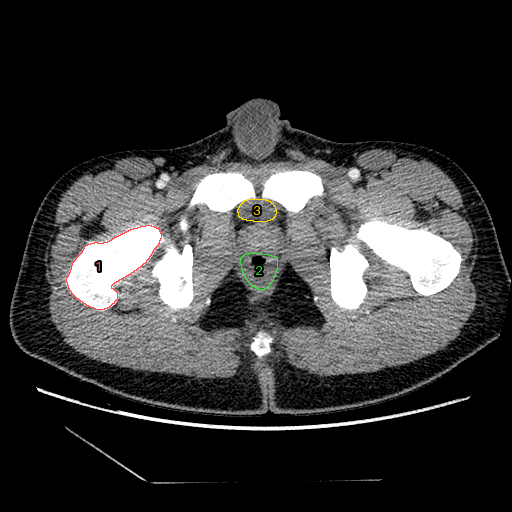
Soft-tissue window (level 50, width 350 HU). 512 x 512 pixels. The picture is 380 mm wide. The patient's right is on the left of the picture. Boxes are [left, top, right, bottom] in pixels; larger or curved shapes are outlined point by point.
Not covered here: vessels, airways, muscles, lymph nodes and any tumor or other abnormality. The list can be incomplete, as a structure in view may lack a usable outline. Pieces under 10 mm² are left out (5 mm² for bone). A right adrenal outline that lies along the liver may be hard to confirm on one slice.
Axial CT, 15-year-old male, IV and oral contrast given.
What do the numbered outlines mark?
1: right proximal femur
2: rectum
3: urinary bladder
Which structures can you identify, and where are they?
Right proximal femur: outline 145,225 158,228 161,238 145,263 111,286 117,292 114,303 104,309 95,309 71,293 66,277 72,262 85,245 106,242 130,229; about 24.5 cm² on this slice
Urinary bladder: [237, 199, 276, 221]; about 4.3 cm² on this slice
Rectum: [240, 253, 277, 289]; about 6.0 cm² on this slice
Prostate: [240, 224, 282, 250]; about 5.4 cm² on this slice
Left proximal femur: outline 369,223 385,223 413,231 424,231 447,241 460,255 457,274 446,287 436,293 431,295 419,293 414,288 411,274 406,269 383,259 360,237 363,226; about 23.2 cm² on this slice
Other bones: [152, 246, 193, 308]; [192, 173, 254, 211]; [252, 332, 269, 355]; [263, 171, 322, 211]; [330, 246, 366, 309]
Outer skin contour: outline 253,99 273,102 282,116 296,128 334,142 385,140 435,150 453,161 469,177 489,212 510,272 509,297 499,331 491,344 435,381 376,405 312,417 265,415 251,419 191,415 136,403 66,375 34,359 18,345 10,324 12,296 32,222 56,181 75,166 99,156 129,150 163,151 200,140 218,130 234,109